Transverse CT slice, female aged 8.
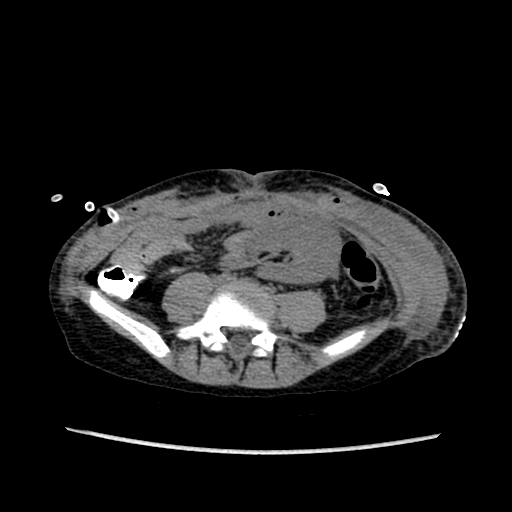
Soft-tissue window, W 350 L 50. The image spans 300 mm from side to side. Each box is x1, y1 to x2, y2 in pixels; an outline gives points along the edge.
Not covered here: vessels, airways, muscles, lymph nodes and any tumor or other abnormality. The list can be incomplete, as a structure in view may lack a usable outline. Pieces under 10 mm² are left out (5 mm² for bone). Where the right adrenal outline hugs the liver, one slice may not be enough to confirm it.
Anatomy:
| Structure | Location |
|---|---|
| Small intestine | outline [248, 201, 295, 204, 334, 225, 341, 241, 335, 274, 316, 283, 293, 284, 263, 279, 254, 270, 222, 265, 220, 259, 227, 252, 222, 243, 241, 228, 238, 223, 215, 225, 188, 233, 186, 237, 193, 251, 179, 249, 169, 252, 145, 272, 131, 269, 120, 261, 110, 261, 113, 252, 130, 233, 151, 218, 165, 216, 184, 220]; about 39.3 cm² on this slice |
| Large intestine | outline [112, 264, 120, 264, 130, 272, 143, 275, 142, 279, 129, 299, 121, 299, 104, 292, 100, 289, 96, 282, 96, 276, 98, 273, 103, 268]; outline [350, 238, 357, 240, 370, 251, 380, 269, 381, 277, 379, 287, 371, 307, 367, 310, 361, 310, 355, 306, 354, 298, 361, 293, 361, 290, 346, 273, 340, 261, 342, 245]; about 10.4 cm² on this slice |
| Skeleton | outline [92, 291, 96, 292, 101, 298, 119, 312, 153, 330, 160, 337, 167, 347, 168, 351, 162, 356, 154, 354, 130, 331, 110, 317, 95, 309, 90, 303]; outline [222, 295, 229, 295, 232, 300, 235, 300, 256, 318, 263, 321, 266, 324, 267, 330, 275, 336, 272, 348, 270, 350, 265, 349, 264, 355, 259, 355, 257, 350, 260, 346, 252, 343, 253, 338, 263, 331, 250, 325, 221, 325, 219, 330, 226, 340, 220, 343, 221, 348, 217, 350, 211, 348, 212, 343, 204, 345, 198, 335, 189, 337, 179, 335, 183, 328, 199, 322, 204, 317, 208, 307]; outline [360, 331, 363, 332, 362, 337, 352, 347, 332, 355, 324, 351, 327, 347] |
| Outer skin contour | outline [206, 168, 233, 168, 258, 173, 288, 168, 327, 172, 413, 213, 451, 249, 465, 279, 467, 309, 453, 342, 443, 352, 361, 389, 276, 397, 219, 397, 177, 391, 118, 377, 79, 359, 70, 350, 60, 330, 48, 295, 50, 272, 60, 249, 86, 219, 101, 208, 161, 180] |